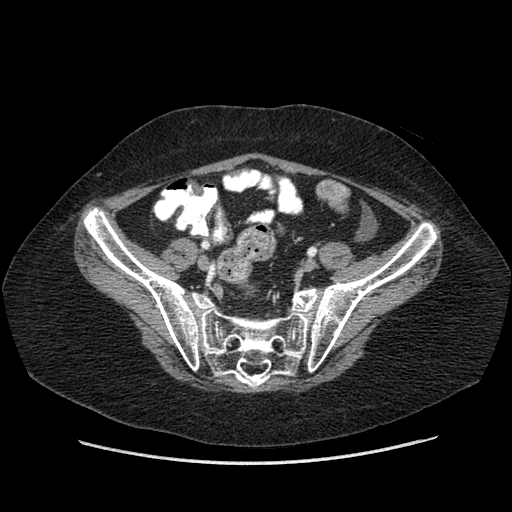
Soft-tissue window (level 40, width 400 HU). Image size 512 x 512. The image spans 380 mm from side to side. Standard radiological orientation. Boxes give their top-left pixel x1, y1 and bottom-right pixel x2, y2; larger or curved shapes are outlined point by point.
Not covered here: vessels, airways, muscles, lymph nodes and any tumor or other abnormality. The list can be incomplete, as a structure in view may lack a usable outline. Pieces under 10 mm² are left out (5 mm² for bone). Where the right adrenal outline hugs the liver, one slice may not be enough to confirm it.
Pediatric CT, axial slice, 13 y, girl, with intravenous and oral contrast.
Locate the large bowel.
Outline [184, 176, 216, 181, 223, 208, 233, 230, 232, 241, 217, 245, 208, 239, 183, 233, 156, 219, 152, 210, 163, 186]; outline [255, 223, 266, 224, 274, 230, 276, 246, 273, 255, 254, 261, 250, 267, 251, 273, 249, 277, 241, 283, 232, 284, 221, 280, 216, 272, 216, 261, 219, 254, 223, 250, 234, 246, 237, 236, 245, 228]; outline [328, 178, 335, 178, 341, 180, 349, 186, 351, 190, 351, 210, 349, 212, 340, 213, 333, 211, 328, 207, 323, 200, 317, 196, 315, 191, 317, 184, 320, 181].
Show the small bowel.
Outline [247, 167, 258, 167, 273, 174, 287, 177, 301, 198, 302, 211, 299, 214, 278, 213, 269, 222, 256, 221, 241, 226, 240, 223, 251, 213, 266, 210, 272, 203, 272, 191, 268, 187, 250, 187, 239, 192, 232, 192, 224, 186, 222, 178, 225, 174].
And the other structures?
- Bone: outline [95, 208, 103, 213, 126, 249, 143, 266, 171, 280, 183, 290, 180, 295, 193, 316, 199, 335, 195, 342, 198, 360, 196, 369, 189, 365, 170, 335, 152, 293, 139, 280, 117, 266, 89, 232, 84, 220]; outline [311, 289, 315, 290, 316, 297, 304, 316, 307, 320, 306, 345, 299, 355, 294, 375, 277, 373, 252, 387, 238, 379, 233, 372, 225, 375, 213, 373, 206, 359, 200, 330, 204, 309, 198, 306, 193, 294, 207, 298, 225, 316, 249, 322, 267, 322, 286, 317, 294, 305, 294, 294] with a hole [235, 337, 240, 345, 230, 351, 227, 348, 229, 341] with a hole [274, 340, 282, 343, 281, 352, 273, 348, 271, 344] with a hole [259, 359, 268, 364, 260, 374, 249, 375, 240, 365, 242, 362, 253, 365]; outline [425, 223, 429, 224, 435, 233, 433, 242, 406, 270, 376, 286, 358, 301, 333, 345, 311, 371, 308, 368, 308, 361, 312, 351, 313, 326, 317, 323, 316, 315, 325, 290, 336, 283, 345, 284, 362, 279, 378, 270]
- Body surface (skin): outline [292, 104, 344, 112, 403, 138, 448, 182, 499, 250, 510, 268, 510, 292, 493, 349, 476, 382, 437, 405, 357, 435, 294, 447, 237, 449, 123, 425, 58, 395, 36, 381, 28, 371, 14, 338, 1, 283, 24, 239, 59, 198, 121, 140, 158, 116, 192, 106, 269, 108]